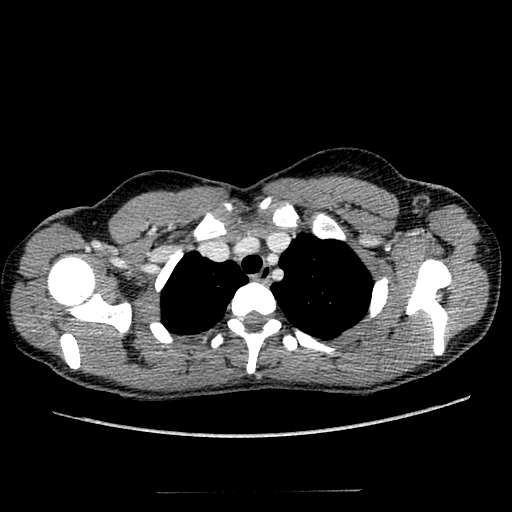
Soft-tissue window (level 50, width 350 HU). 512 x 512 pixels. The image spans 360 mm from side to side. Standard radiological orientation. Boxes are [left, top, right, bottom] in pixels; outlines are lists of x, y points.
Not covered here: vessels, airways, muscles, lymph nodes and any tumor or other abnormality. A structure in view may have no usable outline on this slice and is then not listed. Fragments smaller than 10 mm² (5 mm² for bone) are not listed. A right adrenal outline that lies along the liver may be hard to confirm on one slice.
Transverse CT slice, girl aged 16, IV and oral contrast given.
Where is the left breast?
Outline 335,147 360,148 379,155 410,185 411,196 402,198 375,183 346,175 296,177 278,174 284,168 315,152; 16.1 cm².
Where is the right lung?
Outline 192,253 217,264 232,262 246,280 233,292 221,317 210,326 192,332 173,331 163,321 163,292 175,268 184,257; 22.6 cm².
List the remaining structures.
Right breast: outline 152,170 165,170 185,174 202,179 208,183 199,187 176,191 146,192 113,199 107,198 128,179; 8.0 cm²
Spinal canal: outline 252,311 256,311 263,316 263,326 261,329 257,331 246,331 244,325 244,318 247,314
Esophagus: [259, 265, 270, 280]
Left lung: outline 303,234 344,244 362,265 371,283 363,315 330,337 309,333 295,325 272,290 273,285 285,277 280,258; 36.3 cm²
Bones: outline 67,257 78,258 85,262 94,276 94,286 91,293 77,305 86,303 97,293 111,306 128,304 131,310 131,320 129,327 124,332 120,332 111,324 105,322 91,322 77,318 71,312 76,304 61,303 51,294 48,285 50,272 55,264; outline 66,333 71,334 78,345 80,363 79,366 76,368 71,367 67,363 61,347 60,338; outline 153,323 160,323 168,333 171,338 171,341 167,343 161,342 153,334 151,330 150,326; outline 177,253 181,253 182,256 173,267 164,284 159,290 157,290 155,288 157,279 165,266; outline 207,213 210,213 215,219 223,224 225,233 217,238 208,237 199,240 196,237 195,229; [211, 335, 222, 347]; [226, 204, 230, 208]; outline 239,318 242,318 239,320 244,327 244,331 250,335 257,335 261,333 263,331 264,325 271,319 275,319 281,324 281,326 276,332 266,336 263,339 262,344 257,353 254,370 251,373 248,372 246,367 248,363 248,347 245,338 231,330 228,325 228,322 231,319; outline 250,283 262,285 267,288 271,293 275,302 275,308 271,312 267,314 262,314 253,309 244,316 234,314 232,311 232,301 236,292 243,286; [261, 198, 270, 208]; outline 286,205 290,205 297,215 295,221 296,224 294,226 279,226 276,225 273,220 274,212 277,209 281,209 283,206; [283, 336, 297, 350]; outline 297,332 301,332 309,336 318,343 327,348 330,348 330,350 324,351 319,349 307,348 303,346 298,340; outline 319,214 322,214 335,222 343,232 344,237 322,238 318,236 313,231 313,222; outline 384,278 387,280 387,297 380,311 374,316 372,316 372,291 375,284; outline 431,259 441,262 447,268 451,277 451,281 446,286 440,287 435,292 435,300 443,308 447,316 443,337 444,348 438,355 433,351 434,331 429,315 421,308 410,314 406,313 409,299 416,285 418,271 425,261
Skin surface: outline 337,147 370,151 409,178 453,190 476,210 497,240 501,255 501,281 495,314 480,341 447,368 367,395 262,389 146,401 70,384 26,355 16,343 1,295 1,267 13,249 49,216 68,208 93,204 125,180 147,171 174,170 246,186 313,153